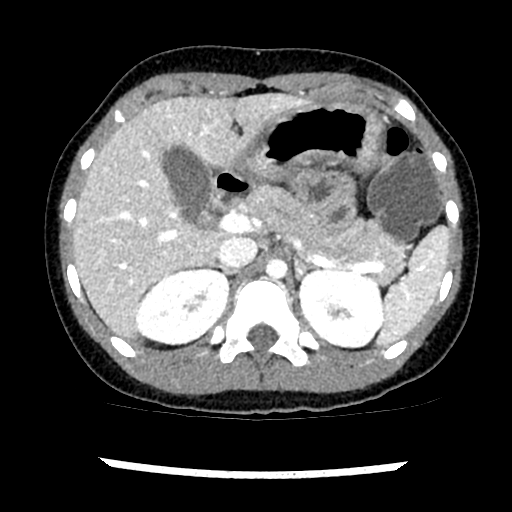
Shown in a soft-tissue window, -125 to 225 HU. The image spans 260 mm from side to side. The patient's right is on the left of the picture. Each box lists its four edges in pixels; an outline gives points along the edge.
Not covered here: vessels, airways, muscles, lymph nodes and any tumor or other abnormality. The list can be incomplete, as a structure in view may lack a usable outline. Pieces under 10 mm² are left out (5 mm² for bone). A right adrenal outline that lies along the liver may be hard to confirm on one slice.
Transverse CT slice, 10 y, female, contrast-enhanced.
Anatomy:
Liver: outline (268, 93) (290, 95) (311, 103) (284, 109) (274, 115) (232, 165) (210, 163) (185, 143) (167, 143) (161, 149) (162, 175) (189, 224) (199, 230) (228, 232) (231, 235) (220, 240) (217, 255) (210, 266) (174, 270) (142, 294) (133, 316) (135, 339) (117, 334) (91, 303) (80, 279) (73, 250) (73, 227) (78, 206) (100, 150) (126, 123) (160, 101) (180, 97) (231, 99); about 62.4 cm² on this slice. Right kidney: outline (193, 269) (216, 270) (227, 280) (227, 301) (217, 320) (205, 332) (185, 343) (168, 344) (142, 335) (135, 320) (145, 294) (164, 278); about 13.8 cm² on this slice. Gallbladder: outline (176, 144) (188, 147) (204, 164) (210, 176) (210, 201) (204, 210) (193, 216) (188, 215) (179, 204) (166, 179) (162, 166) (162, 152) (164, 148); about 6.5 cm² on this slice. Duodenum at left=213, top=171, right=253, bottom=210; about 3.2 cm² on this slice. The right adrenal gland is at left=215, top=262, right=238, bottom=275. Stomach: outline (329, 101) (360, 104) (380, 116) (384, 129) (383, 148) (378, 163) (371, 171) (358, 173) (343, 159) (328, 156) (306, 158) (295, 173) (282, 182) (258, 181) (236, 169) (238, 160) (251, 142) (277, 115); about 21.1 cm² on this slice. The spinal canal is at left=248, top=324, right=276, bottom=350. Pancreas: outline (262, 184) (281, 188) (299, 199) (312, 211) (327, 236) (344, 232) (358, 219) (364, 222) (373, 220) (392, 240) (402, 242) (403, 266) (400, 272) (389, 283) (382, 285) (370, 274) (384, 269) (384, 263) (379, 259) (344, 262) (314, 252) (310, 261) (305, 260) (298, 253) (303, 246) (297, 236) (288, 242) (284, 241) (280, 230) (269, 229) (266, 222) (248, 208) (256, 187); about 15.4 cm² on this slice. Small intestine: outline (303, 166) (319, 170) (343, 171) (354, 176) (357, 185) (357, 214) (352, 225) (333, 235) (328, 235) (323, 230) (313, 210) (290, 188) (291, 180); about 8.3 cm² on this slice. The left adrenal gland is at left=294, top=258, right=320, bottom=280. Left kidney: outline (325, 269) (367, 276) (377, 284) (383, 318) (379, 328) (365, 345) (334, 345) (321, 337) (305, 318) (300, 303) (301, 283) (310, 272); about 13.6 cm² on this slice. Large intestine: outline (395, 123) (403, 125) (425, 149) (444, 191) (443, 207) (438, 217) (423, 225) (417, 236) (410, 240) (393, 237) (374, 216) (367, 199) (384, 156) (387, 128); about 15.3 cm² on this slice. Spleen at outline (439, 226) (447, 228) (448, 247) (445, 269) (432, 304) (404, 336) (388, 344) (377, 345) (376, 341) (384, 323) (384, 300) (388, 291) (406, 278) (412, 254) (423, 239); about 10.9 cm² on this slice. Skeleton: left=63, top=199, right=76, bottom=222; left=67, top=264, right=80, bottom=297; left=80, top=149, right=94, bottom=169; left=111, top=337, right=135, bottom=356; left=115, top=110, right=124, bottom=122; outline (265, 281) (275, 284) (283, 291) (288, 308) (298, 322) (299, 331) (310, 333) (318, 344) (316, 349) (306, 345) (299, 347) (307, 357) (302, 365) (296, 366) (284, 355) (269, 350) (278, 340) (279, 333) (263, 321) (253, 325) (246, 333) (246, 339) (253, 349) (237, 353) (230, 362) (223, 362) (219, 356) (226, 336) (224, 334) (216, 343) (211, 341) (217, 326) (226, 331) (226, 325) (236, 309) (239, 291) (250, 282); left=383, top=340, right=406, bottom=358; left=395, top=100, right=414, bottom=120; left=432, top=152, right=446, bottom=171; left=439, top=272, right=452, bottom=300; left=445, top=200, right=458, bottom=223. Outer skin contour: outline (198, 45) (316, 48) (366, 58) (388, 68) (410, 85) (452, 136) (469, 166) (476, 191) (479, 215) (477, 272) (463, 328) (450, 350) (427, 373) (374, 400) (342, 409) (225, 415) (173, 409) (133, 399) (102, 381) (81, 358) (58, 315) (46, 269) (44, 221) (54, 169) (70, 139) (126, 72) (160, 52).